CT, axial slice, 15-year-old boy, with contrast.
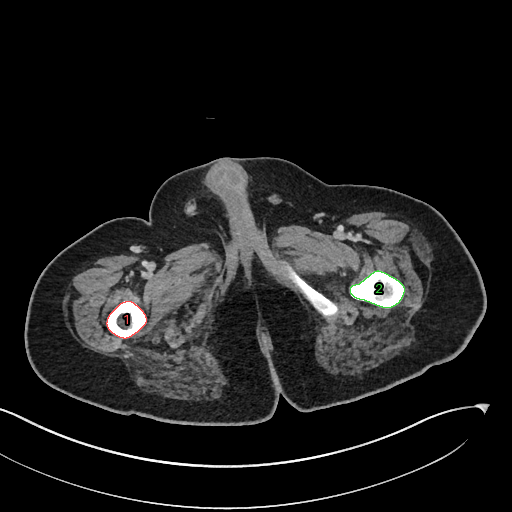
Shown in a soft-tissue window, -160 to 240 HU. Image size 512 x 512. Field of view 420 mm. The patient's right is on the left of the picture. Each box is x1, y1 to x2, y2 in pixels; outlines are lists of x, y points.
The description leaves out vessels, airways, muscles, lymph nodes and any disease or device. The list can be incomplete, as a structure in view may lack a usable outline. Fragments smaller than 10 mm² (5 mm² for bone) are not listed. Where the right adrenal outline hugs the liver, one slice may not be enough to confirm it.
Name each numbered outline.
1: right proximal femur
2: left proximal femur
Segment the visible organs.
- Right proximal femur: x1=106 y1=301 x2=146 y2=338; about 7.3 cm² on this slice
- Left proximal femur: x1=350 y1=270 x2=404 y2=307; about 9.3 cm² on this slice
- Other bones: outline [291, 271, 334, 305, 336, 307, 336, 310, 333, 313, 325, 314, 319, 309, 302, 288, 291, 277]
- Outer skin contour: outline [261, 157, 286, 160, 329, 184, 387, 188, 434, 208, 465, 245, 485, 289, 485, 312, 462, 351, 411, 379, 355, 401, 312, 411, 297, 409, 283, 401, 266, 420, 239, 426, 180, 425, 134, 414, 120, 415, 71, 397, 44, 382, 28, 359, 24, 329, 32, 291, 50, 261, 105, 222, 144, 216, 158, 189, 180, 172, 220, 158]